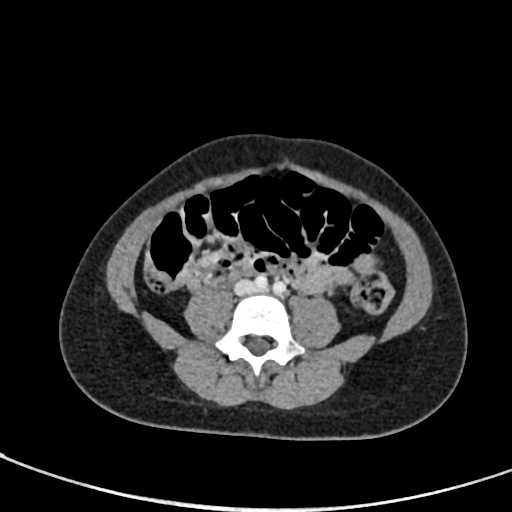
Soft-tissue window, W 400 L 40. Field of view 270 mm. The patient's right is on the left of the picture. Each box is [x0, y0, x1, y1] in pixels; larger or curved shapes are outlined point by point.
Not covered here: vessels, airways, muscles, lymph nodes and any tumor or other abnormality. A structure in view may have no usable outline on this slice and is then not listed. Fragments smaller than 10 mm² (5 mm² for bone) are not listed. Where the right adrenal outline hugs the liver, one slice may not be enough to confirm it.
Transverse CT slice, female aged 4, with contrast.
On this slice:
Large bowel: outline 170,210 178,212 182,218 182,231 193,244 194,260 187,280 180,288 158,294 153,292 143,279 146,248 152,231 160,219; [256, 176, 281, 208]; [350, 270, 395, 315]; area 14.9 cm². Small bowel at outline 289,171 302,173 322,186 366,202 376,210 385,225 377,244 379,267 363,271 350,285 340,285 315,296 299,293 287,273 260,273 240,278 230,289 189,289 187,283 196,262 208,252 219,250 224,241 212,229 196,251 194,242 184,230 180,211 183,199 256,174 259,179 255,204 260,209 272,210 280,205 282,178 with a hole 196,269 210,270 213,274 209,279 197,278 193,274; area 48.6 cm². The bone is at outline 257,296 272,297 283,306 290,335 303,351 292,356 282,365 273,359 267,359 256,374 247,360 242,357 230,359 229,355 216,344 232,328 234,313 238,305 246,298 with a hole 247,333 268,334 278,341 278,346 264,355 256,357 238,341 241,335. Body surface (skin) at outline 234,134 315,138 343,146 391,175 426,213 453,264 467,326 466,356 459,380 445,402 428,417 396,433 369,439 283,440 198,433 143,425 119,417 92,401 75,383 62,357 59,318 72,276 91,240 109,216 164,167 201,144.